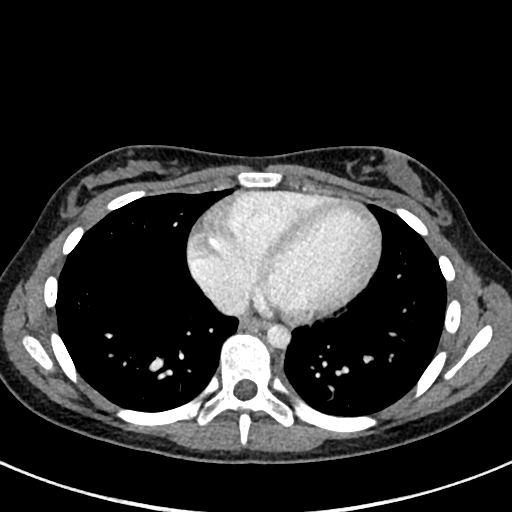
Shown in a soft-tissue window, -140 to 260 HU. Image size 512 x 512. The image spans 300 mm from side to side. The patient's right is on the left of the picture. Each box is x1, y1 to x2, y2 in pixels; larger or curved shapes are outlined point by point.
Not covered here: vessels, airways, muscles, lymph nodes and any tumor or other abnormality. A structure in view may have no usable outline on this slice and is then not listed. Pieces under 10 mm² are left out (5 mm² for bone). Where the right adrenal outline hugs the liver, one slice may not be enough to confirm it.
Axial CT image, female aged 12, contrast given.
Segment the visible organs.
| Structure | Location |
|---|---|
| Spinal canal | outline [243, 381, 249, 381, 253, 383, 256, 387, 255, 394, 249, 399, 241, 399, 234, 393, 236, 385] |
| Right lung | outline [206, 192, 225, 193, 191, 226, 185, 244, 187, 269, 213, 307, 222, 315, 236, 319, 237, 326, 221, 343, 215, 371, 194, 397, 160, 411, 123, 407, 84, 379, 60, 335, 56, 311, 60, 274, 68, 255, 84, 234, 114, 210, 149, 196] with a hole [156, 356, 164, 359, 164, 369, 172, 370, 170, 376, 159, 380, 148, 369] |
| Left lung | outline [370, 206, 377, 206, 400, 218, 419, 235, 435, 257, 445, 281, 443, 324, 431, 359, 402, 396, 370, 413, 326, 413, 310, 405, 297, 392, 286, 375, 284, 362, 294, 330, 310, 328, 339, 317, 368, 288, 382, 256, 382, 230] with a hole [365, 354, 373, 358, 367, 364, 362, 360] with a hole [343, 365, 350, 371, 337, 376, 334, 371] |
| Heart | outline [260, 188, 351, 198, 368, 208, 380, 229, 381, 248, 373, 274, 355, 295, 331, 312, 300, 324, 252, 314, 226, 314, 210, 300, 188, 267, 187, 245, 192, 228, 207, 210, 229, 195] |
| Esophagus | outline [244, 316, 262, 319, 272, 323, 267, 328, 265, 337, 263, 339, 251, 333, 243, 332] |
| Right breast | outline [128, 146, 151, 157, 183, 160, 190, 163, 193, 170, 168, 180, 133, 181, 109, 187, 91, 198, 73, 220, 68, 223, 64, 222, 60, 218, 59, 208, 66, 191, 91, 169] |
| Left breast | outline [385, 149, 406, 155, 413, 163, 415, 172, 423, 182, 432, 191, 440, 191, 444, 194, 452, 217, 451, 224, 440, 224, 419, 201, 387, 180, 378, 178, 356, 180, 346, 173, 343, 167, 346, 161, 376, 154] |
| Bones | outline [26, 337, 31, 337, 39, 343, 51, 361, 51, 367, 49, 369, 46, 369, 27, 350, 23, 342]; outline [50, 277, 55, 279, 57, 283, 57, 291, 54, 304, 48, 306, 44, 300, 44, 286, 47, 279]; outline [53, 334, 59, 337, 73, 363, 76, 378, 75, 381, 72, 380, 66, 374, 55, 356, 51, 344, 51, 337]; x1=63 y1=228 x2=82 y2=253; outline [136, 191, 142, 191, 144, 193, 143, 195, 114, 209, 110, 209, 108, 207, 108, 204, 117, 197]; outline [191, 402, 199, 403, 195, 415, 184, 419, 179, 419, 167, 424, 151, 426, 134, 424, 118, 415, 122, 410, 132, 410, 146, 413, 164, 412, 178, 408]; outline [238, 334, 255, 337, 265, 346, 269, 355, 267, 389, 290, 410, 293, 421, 289, 426, 285, 426, 262, 409, 254, 410, 241, 406, 235, 409, 226, 408, 204, 424, 199, 423, 200, 414, 202, 412, 204, 418, 220, 401, 217, 399, 206, 405, 223, 387, 221, 360, 223, 346, 230, 338] with a hole [242, 378, 251, 379, 258, 387, 256, 395, 244, 402, 233, 395, 235, 383]; x1=204 y1=377 x2=218 y2=393; outline [252, 172, 273, 174, 274, 173, 279, 174, 280, 177, 279, 180, 274, 185, 271, 186, 248, 186, 243, 184, 240, 181, 239, 175, 242, 173]; x1=239 y1=414 x2=250 y2=443; x1=273 y1=378 x2=286 y2=391; outline [300, 402, 313, 410, 329, 416, 337, 418, 367, 417, 375, 422, 372, 425, 356, 431, 338, 432, 328, 430, 302, 419, 296, 412, 296, 407, 299, 405]; outline [398, 209, 406, 210, 414, 215, 425, 226, 427, 233, 421, 234, 410, 226, 398, 214]; outline [441, 352, 445, 353, 445, 359, 439, 373, 426, 390, 421, 394, 416, 395, 417, 386, 420, 378, 434, 358]; x1=439 y1=256 x2=454 y2=280; outline [454, 300, 459, 304, 460, 307, 460, 320, 456, 330, 451, 332, 448, 331, 445, 326, 445, 319, 447, 309]; outline [487, 325, 491, 328, 491, 337, 486, 345, 467, 359, 451, 377, 446, 378, 445, 375, 463, 357, 466, 350, 478, 332] |
| Skin surface | outline [139, 144, 180, 146, 239, 156, 268, 156, 330, 146, 379, 146, 414, 158, 445, 184, 480, 238, 511, 268, 510, 388, 466, 419, 424, 439, 357, 457, 281, 465, 230, 465, 165, 457, 91, 439, 40, 417, 1, 384, 1, 269, 18, 250, 46, 203, 63, 182, 98, 156, 116, 148] |